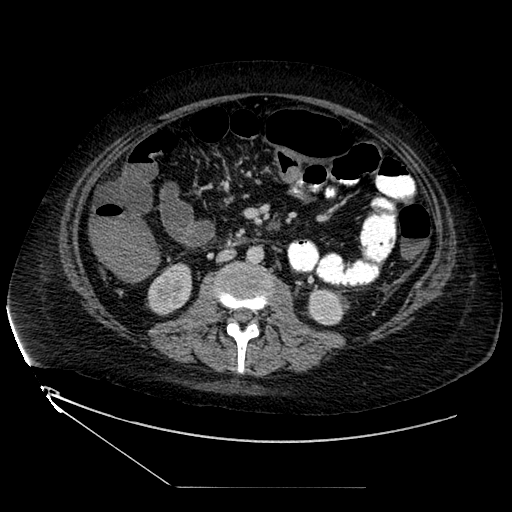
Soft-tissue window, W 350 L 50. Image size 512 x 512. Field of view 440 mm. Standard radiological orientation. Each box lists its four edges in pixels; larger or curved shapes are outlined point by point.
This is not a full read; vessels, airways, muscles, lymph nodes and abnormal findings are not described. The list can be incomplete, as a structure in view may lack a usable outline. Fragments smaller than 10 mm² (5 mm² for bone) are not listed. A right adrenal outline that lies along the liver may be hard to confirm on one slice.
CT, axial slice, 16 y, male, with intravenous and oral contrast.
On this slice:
The large intestine is at outline (113, 177) (119, 180) (121, 200) (125, 208) (148, 225) (159, 245) (160, 257) (157, 266) (136, 283) (123, 282) (108, 271) (96, 259) (90, 246) (88, 220) (94, 189) (98, 182); outline (281, 106) (306, 106) (334, 115) (341, 119) (357, 137) (345, 152) (324, 161) (310, 161) (296, 157) (267, 142) (261, 134) (262, 121) (266, 115) (274, 108); left=397, top=202, right=432, bottom=261. The small intestine is at outline (216, 105) (223, 106) (228, 111) (239, 107) (254, 110) (259, 116) (258, 135) (244, 140) (228, 132) (215, 145) (203, 144) (192, 136) (185, 135) (169, 154) (157, 158) (159, 172) (152, 184) (154, 197) (149, 211) (141, 214) (130, 208) (123, 198) (122, 166) (132, 145) (144, 135) (160, 128) (183, 130) (192, 113) (200, 108); outline (166, 180) (175, 182) (179, 186) (180, 197) (193, 206) (193, 216) (197, 220) (204, 219) (214, 224) (216, 229) (215, 234) (207, 244) (201, 247) (185, 246) (174, 240) (166, 232) (160, 216) (159, 203) (160, 186); outline (361, 139) (376, 142) (385, 154) (402, 160) (413, 175) (418, 191) (413, 198) (396, 207) (395, 240) (376, 278) (366, 285) (334, 286) (313, 271) (300, 273) (294, 270) (288, 262) (286, 248) (293, 239) (304, 237) (313, 241) (321, 255) (338, 253) (345, 264) (354, 261) (360, 254) (360, 229) (370, 210) (369, 202) (377, 195) (374, 179) (366, 176) (353, 186) (343, 187) (333, 198) (320, 196) (313, 203) (303, 204) (286, 193) (272, 156) (277, 149) (303, 163) (326, 164) (346, 155). Right kidney at left=147, top=263, right=191, bottom=315. Duodenum: left=222, top=237, right=265, bottom=247. Spinal canal: left=232, top=307, right=252, bottom=322. Left kidney at left=308, top=289, right=342, bottom=324. Skeleton at outline (239, 285) (244, 286) (246, 288) (248, 298) (253, 299) (259, 296) (263, 297) (265, 301) (263, 307) (253, 311) (248, 307) (230, 307) (219, 300) (219, 291) (225, 292) (235, 300) (238, 297) (235, 291) (237, 289) (237, 286); left=220, top=268, right=237, bottom=287; outline (234, 322) (237, 324) (242, 332) (252, 323) (254, 323) (258, 329) (258, 334) (255, 337) (250, 338) (247, 342) (244, 357) (244, 370) (242, 372) (238, 371) (237, 369) (238, 362) (236, 341) (227, 332) (228, 324). Outer skin contour at outline (235, 60) (307, 62) (347, 72) (396, 98) (426, 126) (465, 184) (489, 238) (499, 271) (503, 300) (501, 323) (493, 350) (483, 364) (453, 383) (409, 401) (360, 413) (293, 417) (242, 413) (221, 407) (193, 407) (143, 395) (71, 371) (37, 369) (27, 362) (8, 318) (6, 297) (28, 227) (59, 168) (78, 143) (113, 108) (135, 92) (188, 68).